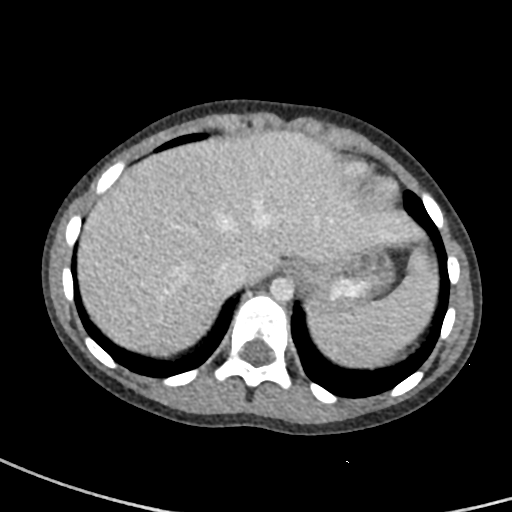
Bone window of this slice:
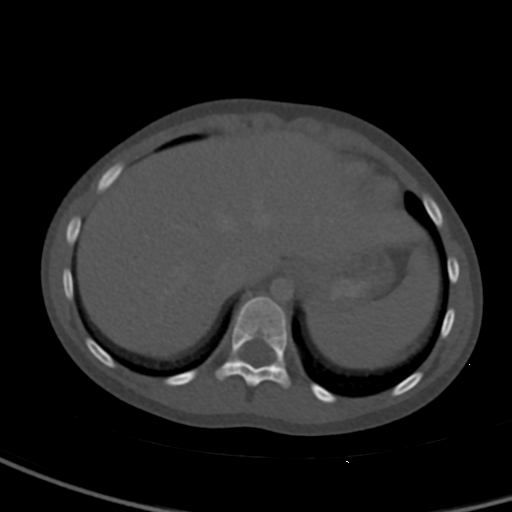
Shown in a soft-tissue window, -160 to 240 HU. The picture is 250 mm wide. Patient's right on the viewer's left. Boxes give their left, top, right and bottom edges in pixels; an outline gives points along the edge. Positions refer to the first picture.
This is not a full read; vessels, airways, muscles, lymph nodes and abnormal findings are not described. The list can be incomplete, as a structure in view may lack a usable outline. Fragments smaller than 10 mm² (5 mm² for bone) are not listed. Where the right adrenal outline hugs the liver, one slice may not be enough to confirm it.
CT, axial slice, female aged 5, with contrast.
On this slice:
[{"structure": "spinal canal", "location": ["left=244, top=341, right=269, bottom=364"]},
{"structure": "right lung", "location": ["outline (229, 310) (230, 315) (227, 328) (215, 348) (196, 367) (192, 367) (186, 371) (181, 371) (172, 375) (165, 376) (145, 375) (123, 365) (116, 360) (105, 347) (124, 358) (130, 359) (135, 364) (141, 364) (147, 368) (155, 368) (158, 370) (162, 364) (165, 364) (166, 368) (170, 368) (176, 366) (179, 363) (183, 364) (184, 360) (188, 357) (192, 360) (195, 354) (216, 333) (224, 315)", "left=175, top=135, right=199, bottom=142"]},
{"structure": "left lung", "location": ["outline (408, 191) (421, 201) (439, 234) (445, 253) (444, 268) (448, 288) (439, 333) (421, 364) (392, 387) (360, 397) (333, 393) (311, 379) (302, 364) (300, 350) (292, 336) (295, 310) (299, 311) (301, 333) (313, 356) (326, 368) (347, 376) (380, 374) (407, 362) (425, 346) (438, 319) (442, 302) (440, 258) (428, 230) (404, 206) (404, 195)"]},
{"structure": "heart", "location": ["left=337, top=156, right=398, bottom=210"]},
{"structure": "esophagus", "location": ["left=282, top=259, right=307, bottom=276"]},
{"structure": "liver", "location": ["outline (274, 130) (297, 132) (325, 146) (336, 158) (339, 187) (355, 208) (368, 212) (400, 210) (423, 232) (426, 241) (401, 246) (367, 245) (326, 260) (284, 255) (268, 274) (232, 289) (218, 304) (202, 334) (178, 351) (137, 351) (113, 339) (90, 314) (82, 296) (78, 269) (84, 228) (104, 194) (131, 168) (163, 152) (205, 141) (242, 139)"]},
{"structure": "spleen", "location": ["outline (416, 247) (423, 248) (428, 254) (436, 280) (433, 306) (422, 331) (389, 363) (354, 367) (329, 357) (312, 335) (308, 302) (312, 300) (331, 309) (347, 309) (382, 299) (406, 276) (410, 256)"]},
{"structure": "stomach", "location": ["outline (371, 246) (381, 248) (393, 264) (394, 278) (389, 287) (371, 300) (350, 307) (332, 307) (320, 302) (315, 297) (311, 286) (304, 280) (308, 270) (316, 264)"]},
{"structure": "bones", "location": ["left=62, top=268, right=72, bottom=299", "left=66, top=216, right=80, bottom=245", "left=86, top=338, right=114, bottom=367", "left=97, top=163, right=123, bottom=192", "left=165, top=370, right=196, bottom=386", "outline (258, 296) (268, 297) (282, 309) (285, 315) (287, 342) (283, 351) (283, 361) (289, 379) (287, 387) (267, 379) (256, 385) (249, 385) (238, 374) (229, 375) (220, 380) (215, 373) (232, 356) (232, 332) (241, 307) (248, 300) with a hole (254, 337) (263, 338) (273, 349) (276, 356) (273, 363) (255, 368) (237, 357) (236, 353) (240, 347)", "left=311, top=384, right=335, bottom=403", "left=392, top=372, right=422, bottom=395", "left=423, top=195, right=443, bottom=227", "left=441, top=308, right=454, bottom=338", "left=448, top=257, right=459, bottom=283"]},
{"structure": "skin surface", "location": ["outline (234, 99) (324, 107) (371, 124) (393, 138) (422, 165) (455, 211) (469, 237) (479, 269) (480, 324) (473, 348) (463, 366) (436, 396) (421, 407) (381, 425) (320, 435) (244, 426) (190, 425) (156, 415) (114, 395) (93, 380) (62, 344) (46, 308) (41, 264) (48, 230) (66, 195) (102, 157) (151, 123) (197, 104)"]}]